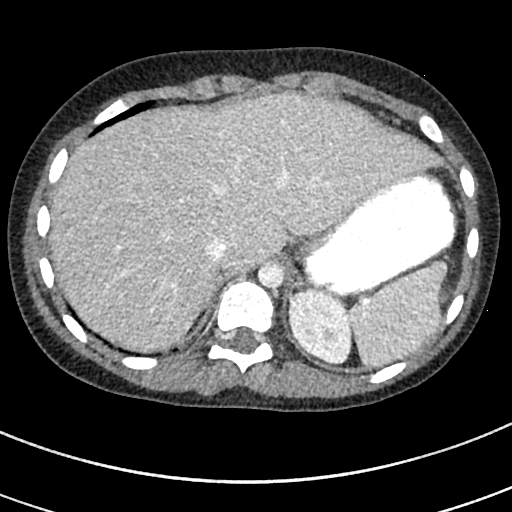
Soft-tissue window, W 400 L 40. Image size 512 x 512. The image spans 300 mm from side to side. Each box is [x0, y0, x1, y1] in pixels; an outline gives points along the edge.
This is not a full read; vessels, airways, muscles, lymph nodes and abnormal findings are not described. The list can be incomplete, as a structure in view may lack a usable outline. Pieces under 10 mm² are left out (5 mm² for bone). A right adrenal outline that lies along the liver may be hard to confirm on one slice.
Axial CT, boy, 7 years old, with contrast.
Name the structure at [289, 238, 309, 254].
Esophagus.
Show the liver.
Outline 290,89 354,104 387,128 430,149 442,164 415,169 393,179 324,228 291,239 274,254 251,267 230,275 217,272 205,290 190,327 172,349 150,354 130,351 90,329 74,311 58,284 49,239 58,182 78,148 101,130 148,110 184,105 216,107; 201.6 cm².
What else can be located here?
- Right lung: outline 138,105 146,105 146,107 131,115 117,119 120,115
- Right adrenal gland: outline 217,276 219,280 211,293 207,306 203,310 201,308 203,302 210,286
- Spinal canal: outline 238,327 251,328 257,334 257,344 249,352 239,352 233,350 228,345 228,337 230,332
- Left adrenal gland: outline 293,267 302,275 307,284 307,287 294,286 291,290 291,296 289,299 289,290 296,277
- Left kidney: outline 307,290 325,292 339,300 345,308 351,331 351,346 347,358 341,363 329,363 308,352 292,332 289,323 290,303 296,294; 12.3 cm²
- Stomach: outline 416,172 433,173 447,187 457,217 453,245 422,265 353,297 343,297 313,286 301,264 308,246 370,196; 41.6 cm²
- Spleen: outline 435,261 444,261 447,271 438,291 441,319 434,333 414,351 396,361 374,367 364,366 358,356 348,309 386,285; 22.7 cm²
- Bones: outline 43,206 47,209 49,214 49,225 45,234 41,235 37,228 37,215 40,208; [39, 258, 53, 287]; outline 63,149 65,150 67,155 66,163 59,177 54,182 51,182 49,179 50,167 55,157; outline 65,315 70,316 81,327 86,337 85,341 81,341 70,331 63,319; outline 118,100 120,100 123,103 126,109 112,117 95,123 95,120 98,115; outline 129,357 151,358 154,359 156,363 148,369 136,369 127,366 123,362 125,358; outline 263,343 266,343 270,347 272,354 271,356 268,359 250,364 244,371 242,371 239,366 230,359 223,357 211,358 208,355 213,345 217,345 223,349 230,349 240,354 251,354 255,351 256,348; outline 242,282 249,282 261,288 271,302 272,313 269,318 270,325 263,331 254,330 246,325 239,325 231,329 223,330 218,324 218,311 223,294 232,285; outline 397,363 404,363 405,366 395,375 380,382 371,381 373,375 382,369; outline 424,116 427,116 435,123 440,131 442,138 441,141 435,141 422,130 420,120; [447, 295, 463, 322]; [460, 169, 474, 196]; [467, 229, 478, 256]
- Skin surface: outline 299,46 352,50 411,70 455,108 480,144 495,180 500,233 489,293 467,339 436,373 422,383 376,403 336,411 286,412 171,405 111,393 64,371 39,347 22,318 10,278 6,242 16,175 41,129 82,87 108,70 138,58 184,50